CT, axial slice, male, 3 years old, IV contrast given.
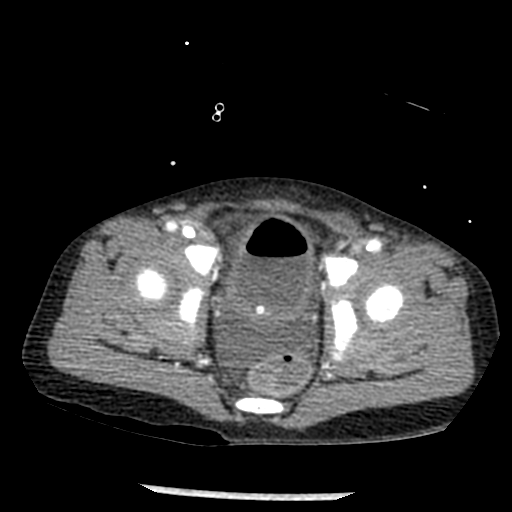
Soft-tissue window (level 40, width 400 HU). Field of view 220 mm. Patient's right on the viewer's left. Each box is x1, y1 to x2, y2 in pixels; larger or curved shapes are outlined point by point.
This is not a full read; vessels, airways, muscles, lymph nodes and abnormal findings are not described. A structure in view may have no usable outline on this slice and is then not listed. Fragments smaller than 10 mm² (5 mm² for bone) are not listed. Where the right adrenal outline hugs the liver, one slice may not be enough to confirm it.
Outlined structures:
[{"structure": "urinary bladder", "location": ["outline [266, 214, 279, 214, 296, 222, 308, 235, 312, 247, 312, 274, 303, 305, 291, 317, 273, 323, 245, 317, 228, 295, 228, 277, 236, 251, 253, 222]"]},
{"structure": "rectum", "location": ["outline [284, 351, 299, 353, 310, 362, 312, 373, 306, 384, 297, 392, 287, 396, 267, 395, 253, 390, 247, 382, 247, 374, 250, 368, 259, 361]"]},
{"structure": "right femoral head", "location": ["outline [143, 269, 152, 269, 158, 272, 164, 278, 166, 283, 166, 289, 163, 296, 160, 299, 149, 300, 143, 297, 139, 292, 136, 277, 138, 273]"]},
{"structure": "left femoral head", "location": ["outline [385, 285, 394, 286, 399, 290, 402, 296, 402, 304, 398, 312, 390, 319, 384, 321, 375, 321, 366, 312, 366, 301, 372, 292]"]},
{"structure": "other bones", "location": ["outline [191, 288, 198, 288, 202, 292, 196, 311, 195, 320, 192, 324, 182, 319, 180, 317, 179, 312, 179, 307, 184, 296, 183, 295]", "outline [196, 245, 209, 246, 217, 250, 211, 266, 205, 274, 200, 273, 192, 266, 185, 253, 186, 248, 189, 246]", "outline [244, 398, 262, 398, 273, 400, 278, 402, 281, 405, 282, 409, 280, 411, 275, 412, 255, 412, 244, 410, 236, 405, 238, 401]", "outline [327, 257, 345, 257, 351, 259, 356, 262, 357, 268, 355, 272, 346, 280, 345, 283, 338, 286, 331, 285, 330, 279, 328, 277, 328, 272, 326, 269, 325, 259]", "outline [340, 300, 345, 300, 350, 303, 355, 316, 355, 323, 357, 326, 349, 339, 347, 345, 341, 351, 335, 347, 334, 343, 336, 337, 336, 330, 332, 313, 332, 305, 336, 304]"]},
{"structure": "skin surface", "location": ["outline [254, 176, 294, 178, 347, 193, 435, 236, 465, 256, 483, 274, 496, 308, 495, 342, 472, 391, 440, 429, 418, 437, 373, 443, 237, 444, 196, 429, 150, 425, 97, 413, 53, 399, 35, 383, 24, 358, 26, 333, 56, 261, 76, 237, 108, 217, 167, 194, 207, 182]"]}]